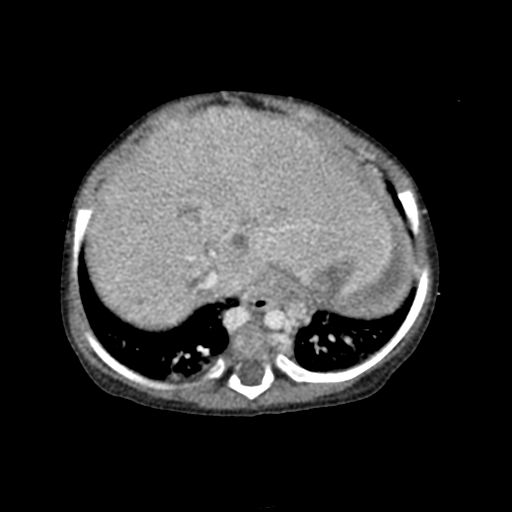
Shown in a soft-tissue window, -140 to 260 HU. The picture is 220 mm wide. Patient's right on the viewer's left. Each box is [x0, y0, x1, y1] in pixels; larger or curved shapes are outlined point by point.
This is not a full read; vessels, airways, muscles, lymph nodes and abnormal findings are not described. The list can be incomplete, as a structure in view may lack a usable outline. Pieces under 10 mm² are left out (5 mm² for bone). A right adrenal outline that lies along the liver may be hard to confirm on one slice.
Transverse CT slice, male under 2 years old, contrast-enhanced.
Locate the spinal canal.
At [239, 360, 263, 384].
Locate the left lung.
Outline 406,302 408,304 403,319 392,336 356,363 344,368 310,370 296,360 296,335 318,312 370,320 392,314.
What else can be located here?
- Right lung: outline 82,264 101,303 121,321 145,332 165,332 181,325 198,309 208,304 220,304 218,318 227,334 225,347 213,354 208,347 199,344 196,347 200,357 197,370 189,374 173,371 162,378 150,377 121,362 101,343 87,318 79,284
- Esophagus: [252, 296, 278, 311]
- Liver: outline 215,106 246,108 278,119 319,151 359,174 370,185 384,211 391,241 389,262 375,281 343,296 342,285 347,270 343,265 333,265 302,283 270,281 207,299 192,307 179,322 164,328 132,323 106,304 96,289 85,252 88,228 104,184 160,125 178,116
- Spleen: outline 382,191 388,194 402,224 411,262 409,284 402,302 392,311 379,317 355,317 333,310 329,300 332,294 339,298 347,297 375,284 390,265 393,254 392,229 380,196
- Stomach: outline 335,266 340,266 344,269 340,279 339,294 335,291 332,291 327,299 319,305 312,307 307,307 303,305 295,292 295,288 299,285 310,284 316,278
- Bones: [74, 209, 91, 257]; outline 88,336 91,337 112,359 128,371 140,377 143,380 147,380 154,383 172,385 173,388 165,390 158,389 146,385 135,379 131,379 120,373 109,365 97,353 91,345; [205, 360, 223, 378]; outline 267,366 269,367 273,379 268,387 254,397 250,398 230,386 229,381 233,375 235,375 238,378 239,382 243,386 251,387 260,385 262,383; outline 424,271 426,272 427,278 426,292 421,307 413,322 396,344 381,359 367,369 352,378 342,381 312,382 297,381 277,364 277,358 281,354 295,365 308,372 336,374 351,370 369,361 388,345 406,320 414,303 420,278; [398, 191, 417, 231]
- Skin surface: outline 218,90 284,94 332,110 389,149 409,172 421,194 433,227 439,260 438,290 433,311 423,335 407,359 380,388 362,399 302,411 243,417 167,411 104,390 86,372 70,344 61,308 63,248 70,207 84,174 104,148 145,112 174,98